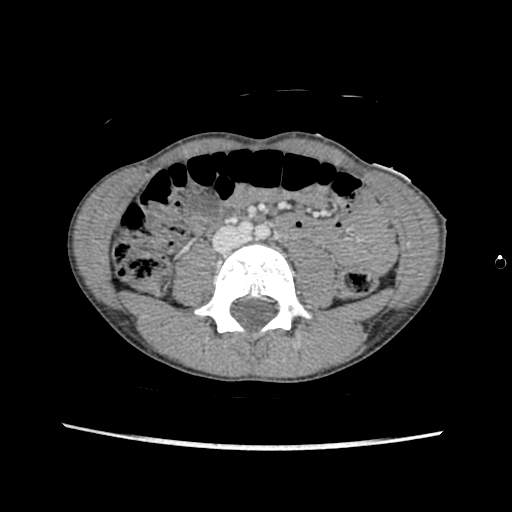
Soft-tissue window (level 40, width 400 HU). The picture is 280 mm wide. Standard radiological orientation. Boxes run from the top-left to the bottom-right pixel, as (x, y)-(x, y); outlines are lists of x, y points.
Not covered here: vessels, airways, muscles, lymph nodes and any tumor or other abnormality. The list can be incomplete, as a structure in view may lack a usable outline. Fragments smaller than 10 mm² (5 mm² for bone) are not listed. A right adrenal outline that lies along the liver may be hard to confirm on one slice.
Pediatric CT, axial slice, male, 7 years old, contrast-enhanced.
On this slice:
Large bowel: outline (244, 147) (289, 150) (314, 156) (334, 164) (337, 174) (327, 186) (296, 192) (248, 187) (220, 174) (212, 184) (194, 189) (187, 198) (188, 229) (173, 254) (172, 277) (167, 293) (154, 295) (125, 284) (113, 268) (112, 241) (118, 220) (132, 197) (136, 196) (146, 205) (162, 206) (173, 192) (168, 168) (171, 163) (205, 152); outline (342, 266) (358, 268) (375, 274) (379, 279) (377, 286) (371, 292) (360, 297) (336, 297) (333, 292) (334, 283) (337, 272)
Small bowel: outline (164, 166) (167, 169) (171, 185) (171, 192) (169, 198) (164, 203) (149, 203) (143, 201) (138, 195) (140, 189) (157, 171); outline (344, 169) (355, 173) (366, 183) (395, 234) (398, 246) (395, 261) (381, 275) (364, 267) (339, 264) (322, 244) (286, 241) (282, 233) (272, 226) (274, 217) (285, 212) (298, 212) (315, 219) (331, 218) (340, 210) (337, 205) (317, 208) (292, 199) (262, 201) (241, 214) (228, 214) (206, 235) (197, 235) (191, 230) (188, 213) (191, 197) (194, 192) (213, 186) (220, 176) (246, 189) (298, 194) (331, 187)
Bone: outline (252, 245) (271, 248) (283, 256) (292, 272) (296, 299) (309, 317) (295, 312) (294, 307) (289, 304) (289, 329) (278, 327) (265, 330) (264, 327) (280, 312) (280, 303) (269, 295) (243, 295) (232, 300) (229, 305) (229, 313) (241, 330) (219, 332) (216, 321) (210, 315) (200, 315) (195, 311) (212, 299) (216, 277) (226, 259) (239, 249)
Body surface (skin): outline (208, 132) (224, 132) (251, 139) (265, 139) (287, 132) (316, 134) (337, 142) (365, 160) (396, 170) (415, 184) (439, 210) (446, 228) (441, 273) (415, 316) (387, 343) (357, 363) (318, 379) (290, 383) (233, 382) (199, 377) (157, 361) (119, 335) (88, 300) (72, 272) (67, 247) (72, 216) (85, 194) (110, 172) (146, 158) (178, 140)